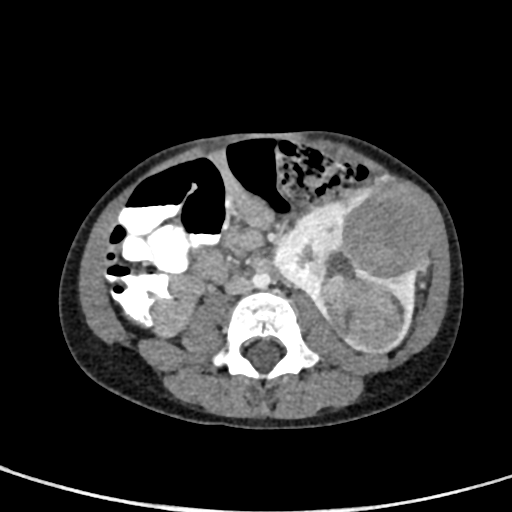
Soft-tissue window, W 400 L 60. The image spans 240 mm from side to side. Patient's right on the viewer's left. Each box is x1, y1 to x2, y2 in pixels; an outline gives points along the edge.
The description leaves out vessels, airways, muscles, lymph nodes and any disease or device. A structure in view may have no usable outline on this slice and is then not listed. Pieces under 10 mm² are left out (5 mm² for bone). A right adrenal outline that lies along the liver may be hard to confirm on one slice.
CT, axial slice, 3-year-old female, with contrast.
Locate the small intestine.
Outline [220, 149, 233, 180, 272, 212, 275, 221, 271, 229, 264, 231, 265, 244, 260, 249, 243, 259, 231, 251, 222, 253, 230, 267, 225, 282, 217, 285, 207, 280, 189, 325, 173, 337, 162, 337, 151, 330, 156, 322, 153, 306, 174, 298, 170, 290, 171, 277, 149, 261, 124, 259, 122, 246, 128, 230, 117, 217, 133, 187, 144, 177, 182, 160, 202, 157] with a hole [227, 195, 235, 199, 238, 215, 231, 215, 230, 226, 222, 231].
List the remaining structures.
- Large intestine: outline [119, 223, 126, 229, 126, 235, 120, 246, 122, 259, 141, 268, 165, 272, 169, 276, 168, 288, 172, 298, 153, 303, 151, 313, 154, 322, 145, 329, 134, 325, 119, 312, 104, 275, 104, 255, 108, 239, 114, 227]; outline [257, 137, 309, 144, 364, 163, 375, 173, 368, 186, 351, 195, 280, 215, 246, 191, 228, 168, 226, 146]
- Left kidney: outline [388, 182, 406, 184, 425, 198, 435, 216, 436, 237, 415, 270, 415, 303, 407, 334, 392, 350, 374, 353, 360, 351, 347, 344, 326, 322, 310, 296, 279, 272, 274, 255, 283, 235, 308, 211]
- Bones: outline [265, 293, 279, 296, 288, 302, 295, 314, 301, 339, 318, 358, 312, 365, 303, 366, 297, 373, 288, 372, 269, 378, 268, 374, 286, 355, 287, 349, 274, 335, 256, 335, 244, 340, 238, 349, 240, 355, 257, 372, 258, 377, 232, 374, 226, 363, 217, 365, 214, 358, 221, 352, 226, 354, 229, 351, 227, 329, 239, 302, 253, 294]
- Skin surface: outline [314, 130, 345, 134, 384, 150, 414, 170, 447, 207, 461, 253, 463, 305, 455, 341, 439, 372, 420, 391, 392, 407, 352, 421, 305, 429, 242, 429, 192, 423, 137, 405, 91, 379, 72, 356, 64, 338, 58, 292, 72, 241, 104, 193, 145, 160, 179, 144, 230, 134]